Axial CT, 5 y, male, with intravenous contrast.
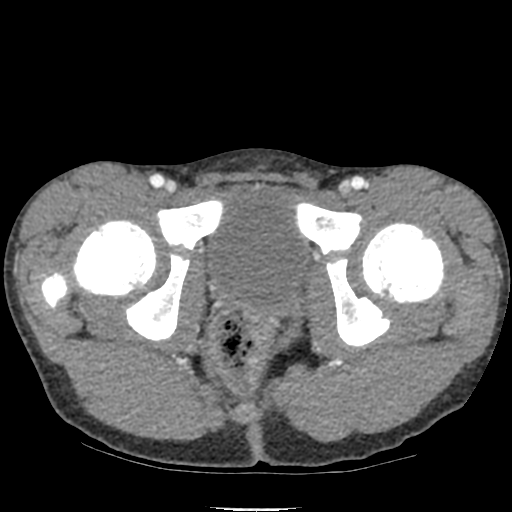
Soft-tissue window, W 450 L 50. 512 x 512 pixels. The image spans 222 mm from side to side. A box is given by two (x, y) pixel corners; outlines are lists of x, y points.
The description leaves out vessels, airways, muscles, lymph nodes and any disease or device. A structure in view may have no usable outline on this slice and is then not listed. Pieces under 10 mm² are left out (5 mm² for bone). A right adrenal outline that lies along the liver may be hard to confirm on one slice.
On this slice:
Urinary bladder: outline (239, 184) (247, 184) (253, 191) (261, 187) (278, 187) (298, 191) (301, 195) (295, 207) (295, 224) (306, 243) (305, 271) (295, 296) (274, 309) (261, 310) (243, 301) (227, 299) (214, 286) (210, 237) (219, 227) (229, 189)
Rectum: outline (227, 303) (246, 305) (262, 314) (268, 314) (276, 320) (279, 327) (273, 355) (258, 388) (248, 397) (236, 396) (225, 388) (207, 346) (208, 326) (217, 310)
Right femoral head: (41, 272)-(67, 309); outline (117, 219) (130, 220) (148, 234) (155, 249) (154, 273) (145, 285) (130, 293) (115, 296) (89, 293) (79, 286) (74, 277) (76, 254) (90, 231)
Left femoral head: outline (397, 222) (417, 226) (435, 241) (441, 252) (444, 278) (438, 293) (431, 299) (418, 303) (388, 301) (376, 295) (363, 279) (361, 259) (367, 244) (383, 227)
Other bones: outline (171, 254) (189, 261) (180, 293) (177, 323) (169, 337) (152, 340) (138, 333) (128, 323) (126, 310) (149, 292) (160, 288) (165, 283) (171, 269); (157, 200)-(222, 249); (296, 203)-(361, 254); outline (339, 259) (347, 260) (346, 279) (354, 294) (358, 298) (367, 298) (381, 310) (381, 316) (389, 320) (388, 328) (381, 335) (361, 346) (347, 344) (337, 331) (334, 293) (326, 265)
Skin surface: outline (254, 148) (282, 150) (341, 166) (422, 166) (445, 174) (473, 190) (493, 213) (510, 247) (511, 270) (507, 299) (510, 304) (481, 375) (456, 409) (424, 431) (392, 449) (345, 463) (318, 467) (192, 467) (141, 459) (94, 440) (68, 423) (53, 407) (1, 294) (1, 251) (18, 214) (47, 182) (85, 164) (174, 164)